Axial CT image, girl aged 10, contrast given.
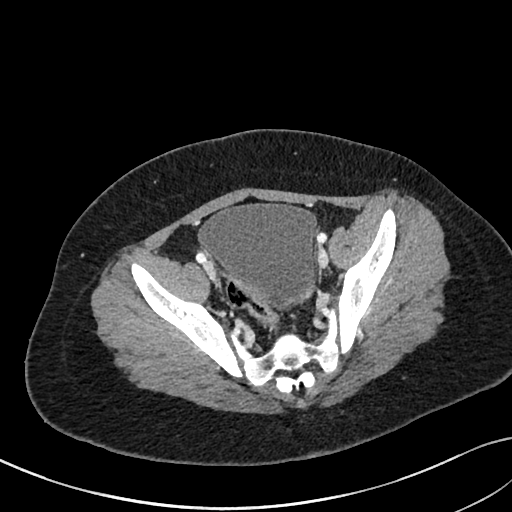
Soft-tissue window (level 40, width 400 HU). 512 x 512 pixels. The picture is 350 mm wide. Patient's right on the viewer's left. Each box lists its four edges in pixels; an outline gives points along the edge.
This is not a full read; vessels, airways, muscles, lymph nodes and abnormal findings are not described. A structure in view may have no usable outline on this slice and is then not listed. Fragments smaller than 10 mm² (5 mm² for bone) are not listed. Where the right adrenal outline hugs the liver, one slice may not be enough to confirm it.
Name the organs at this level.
Bladder, large bowel, rectum and uterus with cervix.
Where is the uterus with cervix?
Outline (267, 297) (276, 298) (285, 302) (293, 302) (294, 305) (291, 308) (284, 311) (278, 310) (274, 308) (266, 300).
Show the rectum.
Outline (251, 298) (258, 298) (268, 305) (277, 314) (279, 322) (275, 325) (271, 325) (263, 323) (256, 319) (248, 308) (248, 301).
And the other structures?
Bladder: outline (245, 203) (288, 204) (306, 209) (317, 217) (312, 238) (313, 281) (303, 296) (282, 299) (256, 289) (223, 266) (200, 242) (198, 231) (210, 216)
Large bowel: outline (228, 279) (235, 282) (248, 293) (245, 306) (243, 308) (231, 307) (228, 304) (225, 295) (225, 286)
Bone: outline (135, 263) (146, 270) (172, 295) (187, 302) (197, 303) (207, 311) (221, 327) (241, 372) (240, 376) (228, 372) (180, 329) (152, 309) (132, 274) (132, 265); outline (324, 309) (330, 312) (333, 310) (335, 315) (336, 334) (334, 341) (337, 346) (335, 368) (326, 371) (317, 359) (310, 359) (295, 369) (282, 367) (275, 369) (270, 377) (260, 385) (252, 383) (246, 375) (244, 360) (239, 356) (232, 339) (236, 329) (239, 331) (235, 335) (237, 341) (253, 359) (267, 354) (282, 337) (288, 335) (292, 335) (304, 343) (319, 346) (326, 339) (329, 332) (330, 318) (324, 312); outline (306, 372) (309, 372) (314, 379) (313, 384) (309, 387) (307, 387) (302, 381) (300, 381) (297, 384) (297, 386) (293, 384) (291, 386) (290, 391) (286, 392) (281, 391) (276, 385) (277, 378) (287, 377) (296, 380) (303, 373); outline (388, 210) (391, 210) (395, 219) (392, 257) (380, 278) (366, 313) (358, 322) (350, 347) (343, 353) (340, 341) (339, 297) (343, 288) (344, 276) (371, 247) (380, 222)
Body surface (skin): outline (266, 128) (332, 135) (404, 156) (432, 174) (510, 244) (510, 377) (364, 445) (320, 459) (290, 461) (269, 467) (209, 468) (154, 463) (116, 455) (53, 428) (41, 417) (30, 399) (24, 364) (30, 336) (52, 283) (58, 254) (74, 223) (111, 184) (160, 154) (195, 142)